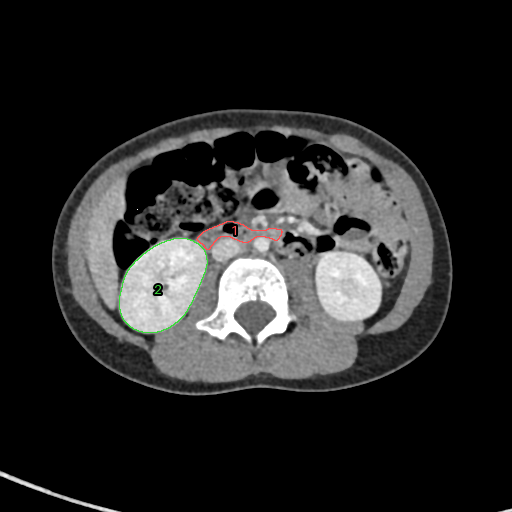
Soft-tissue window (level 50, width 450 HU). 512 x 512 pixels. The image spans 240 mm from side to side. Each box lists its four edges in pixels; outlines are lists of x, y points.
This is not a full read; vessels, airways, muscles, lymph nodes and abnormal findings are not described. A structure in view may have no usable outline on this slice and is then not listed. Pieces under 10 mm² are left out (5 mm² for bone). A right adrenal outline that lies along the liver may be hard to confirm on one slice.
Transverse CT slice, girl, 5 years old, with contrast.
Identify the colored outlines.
1: duodenum
2: right kidney
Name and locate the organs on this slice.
| Label | Position |
|---|---|
| Liver | outline (120, 175) (123, 176) (122, 208) (113, 223) (110, 233) (110, 254) (116, 278) (115, 305) (111, 309) (100, 294) (90, 271) (87, 256) (87, 229) (95, 206); 6.2 cm² |
| Large intestine | outline (260, 129) (304, 135) (311, 140) (292, 157) (261, 168) (261, 176) (249, 192) (247, 204) (238, 219) (223, 219) (193, 236) (165, 237) (142, 251) (124, 270) (116, 266) (112, 254) (112, 233) (125, 206) (127, 172) (155, 154) (188, 142) (208, 140) (237, 130) (253, 133); left=370, top=164, right=384, bottom=184; outline (393, 239) (406, 240) (408, 243) (408, 251) (399, 274) (392, 278) (385, 278) (381, 276) (376, 269) (371, 258) (371, 251) (373, 245) (377, 241); 33.1 cm² |
| Right kidney | outline (173, 238) (193, 240) (204, 249) (207, 264) (199, 287) (185, 314) (170, 327) (157, 332) (133, 329) (123, 320) (119, 309) (124, 276) (143, 253); 13.4 cm² |
| Duodenum | outline (226, 221) (238, 222) (252, 230) (265, 230) (268, 228) (276, 228) (281, 229) (282, 232) (277, 240) (264, 236) (257, 236) (248, 242) (242, 242) (229, 236) (221, 236) (213, 243) (209, 249) (206, 249) (196, 239) (203, 231); 2.6 cm² |
| Small intestine | outline (317, 141) (344, 156) (359, 158) (368, 164) (369, 179) (377, 186) (389, 188) (398, 201) (410, 230) (409, 237) (376, 239) (366, 255) (342, 248) (329, 249) (310, 264) (293, 253) (280, 253) (276, 246) (287, 229) (307, 236) (319, 234) (320, 228) (312, 222) (290, 213) (256, 213) (247, 223) (242, 221) (251, 193) (262, 180) (264, 169) (291, 160); 25.5 cm² |
| Left kidney | outline (332, 251) (356, 254) (367, 261) (376, 272) (381, 284) (381, 301) (379, 307) (370, 316) (344, 321) (331, 317) (322, 307) (316, 291) (315, 271) (319, 259); 8.4 cm² |
| Bones | outline (240, 258) (269, 262) (278, 270) (286, 287) (287, 314) (291, 318) (282, 332) (270, 334) (260, 342) (258, 334) (276, 316) (276, 311) (259, 296) (254, 300) (242, 302) (233, 313) (233, 318) (249, 336) (248, 340) (235, 331) (231, 331) (222, 339) (196, 326) (199, 321) (209, 317) (216, 310) (221, 279) (228, 267) |
| Skin surface | outline (225, 109) (293, 110) (340, 117) (364, 126) (392, 143) (422, 174) (445, 224) (452, 283) (447, 312) (439, 331) (412, 361) (378, 379) (337, 390) (255, 388) (189, 395) (155, 389) (123, 377) (93, 358) (75, 338) (60, 309) (52, 274) (54, 233) (70, 193) (95, 162) (123, 142) (179, 118) |